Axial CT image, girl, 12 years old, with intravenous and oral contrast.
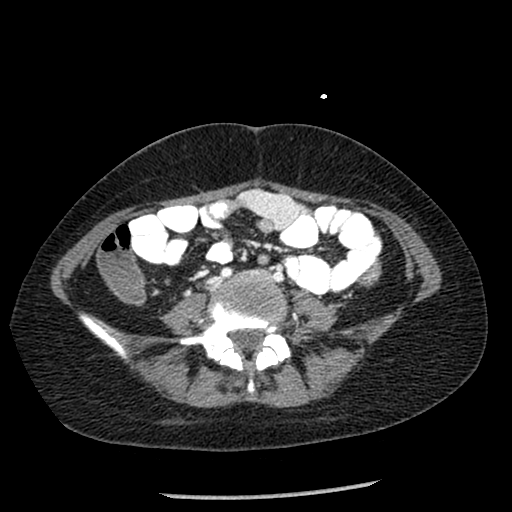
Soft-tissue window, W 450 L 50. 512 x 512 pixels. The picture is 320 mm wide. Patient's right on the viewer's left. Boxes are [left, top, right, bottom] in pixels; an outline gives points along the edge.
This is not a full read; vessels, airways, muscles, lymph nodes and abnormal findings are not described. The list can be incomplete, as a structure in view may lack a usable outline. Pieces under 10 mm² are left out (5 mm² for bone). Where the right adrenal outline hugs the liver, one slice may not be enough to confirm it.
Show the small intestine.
Outline 250,188 286,194 309,208 334,205 365,214 379,230 379,255 346,287 330,293 313,293 288,277 282,258 308,254 328,264 337,264 348,253 338,235 319,232 315,245 294,248 279,239 278,231 263,232 257,225 261,217 248,209 237,210 226,219 233,239 234,257 230,262 219,264 205,257 210,245 218,242 222,234 218,229 203,225 200,220 188,233 168,231 170,238 186,238 188,241 176,264 153,263 134,251 130,220 154,214 164,207 200,206 230,198; [257, 254, 270, 264].
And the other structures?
Large intestine: outline 123,221 129,227 131,248 144,277 146,300 139,304 128,304 119,299 102,279 96,264 95,251 98,244; outline 378,259 381,263 381,273 379,278 372,286 364,287 358,282 358,279
Bones: outline 83,316 89,318 104,330 109,336 114,338 121,346 124,353 121,354 95,333 85,323 82,317; outline 247,276 268,278 279,290 287,310 285,319 275,326 272,333 285,340 289,355 260,370 255,361 265,346 263,341 269,333 266,328 238,328 226,333 234,351 241,358 240,370 208,356 200,342 188,344 180,341 202,335 215,322 211,316 211,298 215,290 236,278; [248, 381, 253, 391]
Skin surface: outline 217,122 251,126 306,124 333,130 372,149 433,200 467,246 479,271 485,295 485,347 479,363 463,384 434,407 388,429 325,443 264,451 198,452 111,445 75,432 58,417 32,379 11,325 18,291 34,257 53,229 84,194 132,154 174,132